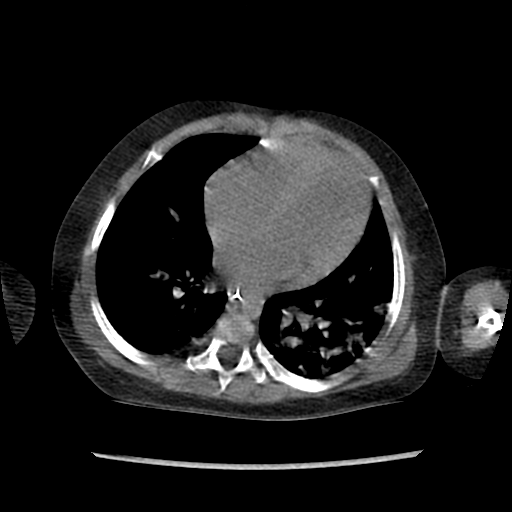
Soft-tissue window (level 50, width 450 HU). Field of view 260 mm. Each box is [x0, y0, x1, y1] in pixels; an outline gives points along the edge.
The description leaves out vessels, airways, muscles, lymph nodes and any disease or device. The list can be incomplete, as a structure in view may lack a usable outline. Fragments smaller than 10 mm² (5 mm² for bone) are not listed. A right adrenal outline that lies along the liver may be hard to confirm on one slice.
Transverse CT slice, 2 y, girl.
Structures:
| Label | Position |
|---|---|
| Spinal canal | [218, 345, 241, 366] |
| Right lung | outline 202,134 228,134 249,139 247,149 219,166 203,184 203,222 211,241 211,268 198,283 194,282 188,269 185,271 191,288 195,287 203,294 222,292 227,298 223,310 200,335 191,335 188,341 168,351 152,353 126,340 104,311 96,284 98,250 116,210 137,180 176,145 with a hole 158,269 166,271 170,278 165,281 151,278 149,275 with a hole 175,284 185,292 178,300 171,296 171,288 |
| Left lung | outline 374,201 383,214 393,260 393,286 383,324 361,354 343,369 317,378 294,373 276,360 258,335 264,303 274,294 310,286 336,268 362,236 |
| Heart | outline 286,135 322,138 353,155 371,182 371,204 359,240 333,270 305,287 257,297 240,283 226,284 214,270 214,247 206,222 204,187 208,178 232,159 268,139 |
| Esophagus | [230, 287, 245, 303] |
| Bones | [92, 204, 113, 249]; outline 93,303 99,306 107,321 117,334 135,349 140,355 140,358 147,363 138,363 130,359 110,342 96,320 92,305; [144, 151, 160, 165]; outline 214,339 223,341 223,343 219,345 215,353 215,356 219,365 226,372 234,370 238,366 242,354 245,350 247,350 251,358 252,364 264,374 264,378 262,380 257,380 247,369 240,370 235,371 231,375 231,378 228,382 224,386 222,386 218,376 219,371 217,369 207,367 202,369 197,367 193,369 189,368 187,366 187,360 193,359 204,353; outline 258,344 260,344 266,350 284,373 289,372 308,380 314,380 328,386 319,391 306,391 295,388 283,381 276,379 261,361 256,351 256,347; [371, 178, 379, 186]; outline 395,237 402,256 404,267 404,285 401,305 395,321 391,324 392,314 389,310 389,304 392,302 395,281; [477, 308, 500, 336] |
| Skin surface | [1, 264, 40, 331]; outline 204,99 325,110 360,124 390,146 423,195 447,265 454,271 491,266 510,272 510,301 484,367 471,376 438,367 418,389 398,401 336,415 295,420 241,419 144,407 117,401 99,389 67,350 48,308 46,298 58,231 87,178 125,135 166,108 |